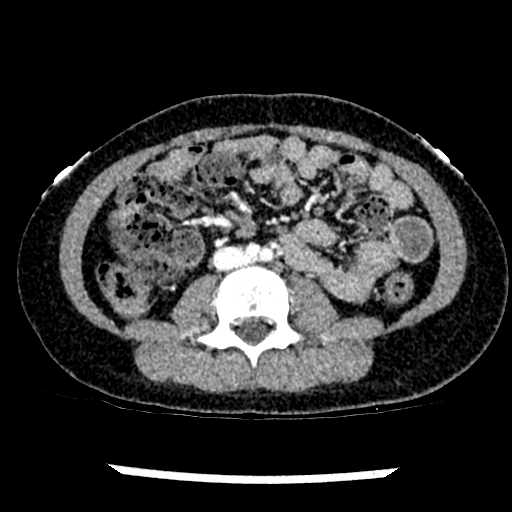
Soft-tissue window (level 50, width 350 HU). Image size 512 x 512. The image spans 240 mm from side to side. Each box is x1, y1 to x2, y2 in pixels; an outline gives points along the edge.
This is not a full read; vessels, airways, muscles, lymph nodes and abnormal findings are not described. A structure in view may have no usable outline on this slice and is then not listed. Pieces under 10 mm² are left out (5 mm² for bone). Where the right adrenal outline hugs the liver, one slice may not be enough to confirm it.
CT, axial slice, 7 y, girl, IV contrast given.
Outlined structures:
Large intestine: outline [100, 262, 109, 262, 123, 266, 137, 273, 147, 281, 150, 286, 150, 292, 148, 296, 148, 311, 145, 316, 127, 321, 118, 313, 101, 290, 96, 279, 95, 271]; outline [397, 271, 405, 271, 409, 274, 413, 280, 413, 290, 407, 302, 400, 307, 392, 308, 385, 305, 382, 299, 382, 294, 384, 291, 384, 284, 387, 278]
Small intestine: outline [255, 134, 268, 134, 278, 140, 296, 135, 308, 147, 324, 145, 341, 153, 357, 153, 370, 164, 376, 161, 387, 164, 393, 175, 413, 194, 414, 205, 400, 214, 424, 217, 431, 226, 433, 245, 428, 254, 416, 264, 399, 261, 378, 277, 371, 294, 362, 303, 331, 293, 312, 271, 289, 267, 282, 253, 281, 238, 303, 220, 317, 217, 329, 225, 335, 243, 321, 253, 345, 267, 370, 231, 370, 227, 353, 212, 369, 189, 350, 185, 341, 172, 330, 165, 320, 169, 311, 182, 299, 178, 297, 181, 305, 195, 290, 205, 285, 205, 269, 186, 255, 185, 246, 178, 233, 190, 220, 189, 214, 206, 205, 203, 180, 224, 200, 232, 205, 250, 195, 268, 170, 284, 154, 285, 118, 259, 110, 245, 107, 216, 116, 208, 117, 187, 125, 176, 133, 171, 143, 171, 174, 148, 210, 145, 223, 139]
Bones: outline [246, 267, 263, 268, 274, 273, 282, 281, 287, 291, 286, 322, 298, 337, 284, 347, 263, 350, 255, 362, 237, 346, 219, 348, 200, 339, 211, 333, 219, 323, 214, 301, 220, 293, 222, 283, 230, 274] with a hole [241, 315, 266, 315, 276, 321, 277, 328, 260, 343, 254, 346, 247, 344, 228, 326, 231, 320]
Skin surface: outline [241, 93, 320, 94, 361, 105, 432, 144, 473, 188, 491, 215, 510, 257, 510, 300, 487, 347, 458, 377, 421, 398, 362, 409, 317, 415, 195, 413, 132, 403, 105, 395, 77, 381, 49, 355, 24, 312, 17, 282, 22, 236, 46, 189, 69, 165, 143, 118, 193, 98]